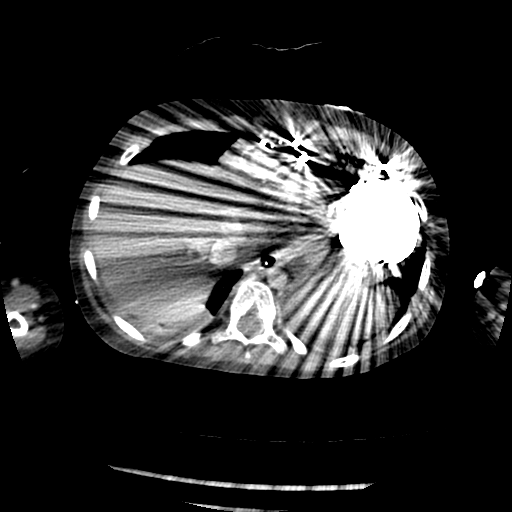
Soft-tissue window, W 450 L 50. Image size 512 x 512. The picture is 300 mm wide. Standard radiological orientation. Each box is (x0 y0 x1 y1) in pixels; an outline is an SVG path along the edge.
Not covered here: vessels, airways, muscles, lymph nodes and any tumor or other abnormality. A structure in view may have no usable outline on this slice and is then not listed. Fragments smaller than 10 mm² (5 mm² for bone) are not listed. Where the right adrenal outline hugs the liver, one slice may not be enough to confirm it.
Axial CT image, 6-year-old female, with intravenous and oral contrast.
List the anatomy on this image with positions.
Spinal canal: (239 315 264 335)
Right lung: outline M191 129L210 131L233 129L240 135L214 164L175 159H167L158 163L136 162L137 155L155 138Z; outline M227 268L238 269L241 272L240 276L231 288L228 296L218 310L212 312L207 307V301L214 284V275L218 271Z
Left lung: outline M422 245L425 247V254L416 288L410 297L404 312L398 317L396 315L398 310V300L387 284V282L389 279L396 278L401 275L406 260L418 247Z
Esophagus: (256 251 278 269)
Liver: outline M152 160L191 162L229 176L274 206L288 226L266 241L245 249L225 238L206 245L205 261L214 273L211 282L190 315L161 330L148 328L121 308L100 273L92 239L103 194L111 180L128 166Z
Spleen: outline M338 295L387 298L389 300L388 308L381 321L374 327L363 333L350 336L334 335L318 329L303 315L302 306L308 301Z
Bones: (7 311 27 336); (83 250 95 278); (88 196 100 219); outline M115 316L120 317L134 327L142 335L144 340L143 341L133 338L125 332L116 323L114 319Z; (120 144 139 164); (183 331 199 346); outline M252 275L255 276V281L263 284L270 292L273 303L276 306L272 329L285 344L282 352H277L268 343L245 344L237 339L213 340L214 336L219 333L222 334L227 329L230 322V308L238 288L241 282Z with a hole M254 302L258 309L257 316L262 321V328L248 340L237 329L236 324L239 317Z; (285 328 306 354); (330 356 355 367); outline M408 313L410 314V317L405 327L396 336L384 342V340L390 334L394 326Z; (411 192 425 219); (419 255 430 290)
Skin surface: outline M15 274H28L42 280L57 295L63 308V330L59 342L44 359L39 361H29L20 353L12 334L6 308L1 300L3 297L1 281Z; outline M206 98L227 101L273 98L312 105L343 106L388 126L419 155L435 184L437 206L447 226L449 263L447 282L435 320L416 345L360 373L300 379L230 373L129 355L109 345L88 324L74 297L68 249L78 199L90 173L116 133L140 112L167 102Z; (472 270 510 344)